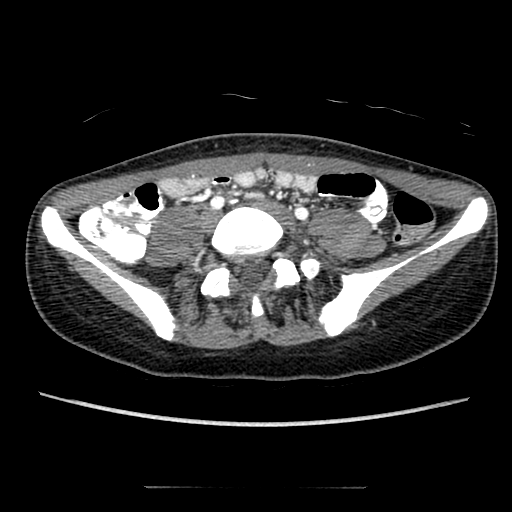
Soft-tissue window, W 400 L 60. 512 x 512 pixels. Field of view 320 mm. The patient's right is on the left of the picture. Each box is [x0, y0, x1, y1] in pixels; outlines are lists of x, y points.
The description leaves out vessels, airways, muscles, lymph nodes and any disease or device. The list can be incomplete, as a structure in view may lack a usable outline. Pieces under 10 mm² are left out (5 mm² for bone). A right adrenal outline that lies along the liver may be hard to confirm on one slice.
CT, axial slice, 15 y, female, with intravenous and oral contrast.
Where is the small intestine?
Outline 259,167 307,175 328,172 371,174 385,188 387,212 380,222 371,221 360,210 364,205 361,199 316,198 296,189 275,186 267,179 246,188 228,181 178,197 169,197 159,181 163,177 199,179 232,175; about 18.4 cm² on this slice.
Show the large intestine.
Outline 151,181 159,184 165,196 165,203 151,221 146,251 139,261 132,264 122,262 81,235 78,221 82,213; [390, 189, 437, 246]; about 25.2 cm² on this slice.
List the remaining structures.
- Skeleton: outline 48,207 57,212 71,235 94,257 120,276 148,288 160,296 173,319 174,327 171,338 165,339 159,336 149,319 130,296 98,267 70,251 53,245 48,240 42,228 42,214; [201, 268, 229, 296]; outline 244,207 257,208 272,218 279,226 281,236 271,247 263,251 254,253 223,253 212,243 216,226 226,214 236,208; [252, 297, 262, 315]; [273, 258, 299, 287]; [300, 259, 319, 278]; outline 409,258 411,259 407,263 394,270 368,294 361,304 357,316 351,323 335,335 330,335 326,331 319,318 324,306 333,300 341,291 343,287 342,278 344,276 387,268; outline 476,198 482,198 487,205 487,215 481,227 476,231 453,239 430,251 425,252 425,249 439,241 457,223 468,205
- Outer skin contour: outline 235,132 282,132 331,138 447,170 482,186 493,200 497,216 497,270 491,298 478,321 444,348 394,369 335,380 286,382 158,377 98,357 55,333 32,301 25,270 28,224 39,200 51,188 70,178 179,142